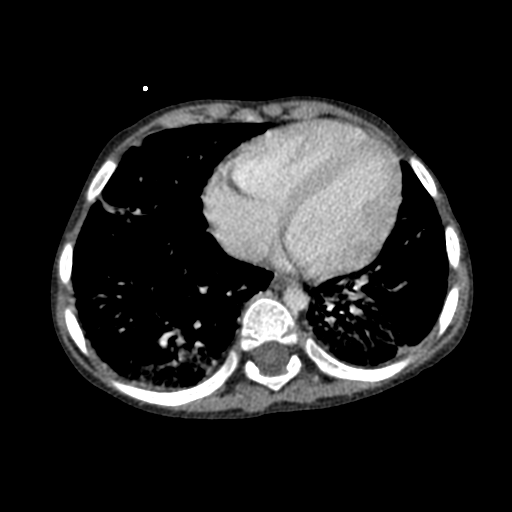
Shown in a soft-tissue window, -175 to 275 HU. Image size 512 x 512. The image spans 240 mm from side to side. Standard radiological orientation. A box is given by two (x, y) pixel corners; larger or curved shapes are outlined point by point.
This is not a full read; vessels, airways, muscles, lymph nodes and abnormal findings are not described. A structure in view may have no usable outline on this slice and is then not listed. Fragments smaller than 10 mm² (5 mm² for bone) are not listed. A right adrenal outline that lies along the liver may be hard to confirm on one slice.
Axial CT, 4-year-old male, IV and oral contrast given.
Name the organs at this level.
Spinal canal, right lung, left lung, heart and esophagus.
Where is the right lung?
Outline (208, 124) (260, 124) (264, 128) (260, 133) (240, 138) (220, 158) (205, 179) (199, 199) (206, 224) (204, 231) (221, 250) (230, 258) (271, 273) (271, 278) (265, 288) (258, 289) (246, 299) (234, 300) (237, 314) (229, 324) (234, 326) (233, 335) (214, 355) (204, 375) (195, 384) (175, 387) (157, 384) (143, 377) (124, 377) (110, 367) (94, 345) (106, 324) (94, 317) (81, 315) (78, 308) (80, 298) (74, 289) (74, 249) (90, 209) (96, 203) (108, 214) (123, 217) (127, 224) (132, 223) (131, 217) (152, 215) (137, 206) (115, 205) (104, 197) (106, 185) (131, 148) (141, 148) (149, 136) (165, 130) with a hole (130, 277) (134, 278) (133, 288) (128, 284) (115, 284) (117, 279) with a hole (244, 281) (248, 286) (246, 290) (235, 292) (231, 298) (225, 295) (230, 287) (234, 290) with a hole (197, 282) (211, 286) (205, 296) (194, 292) with a hole (98, 291) (109, 294) (116, 291) (133, 299) (127, 309) (135, 321) (122, 340) (110, 338) (113, 330) (111, 316) (121, 302) (115, 306) (110, 303) (98, 311) (92, 302) (82, 298) with a hole (197, 317) (203, 318) (202, 330) (208, 340) (195, 352) (186, 344) (179, 346) (173, 340) (164, 347) (150, 346) (141, 340) (142, 337) (156, 337) (163, 319) (168, 319) (171, 326) (182, 326).
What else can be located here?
Spinal canal: (255, 342)-(288, 373)
Left lung: (338, 338)-(354, 343); outline (404, 164) (411, 169) (435, 206) (443, 229) (447, 258) (441, 306) (430, 329) (416, 343) (409, 343) (403, 338) (400, 330) (380, 309) (377, 300) (366, 291) (371, 278) (382, 268) (377, 260) (399, 219) (398, 212) (404, 200) with a hole (404, 279) (408, 284) (395, 293) (379, 286) (383, 282) (392, 287)
Heart: outline (314, 119) (351, 124) (387, 143) (397, 156) (400, 172) (399, 204) (377, 252) (362, 267) (323, 280) (293, 277) (230, 253) (214, 234) (203, 207) (203, 195) (212, 175) (238, 148) (277, 128)
Esophagus: (272, 275)-(288, 291)
Bones: (59, 244)-(71, 282); (65, 309)-(86, 352); outline (108, 161) (112, 162) (115, 166) (100, 191) (93, 198) (89, 199) (88, 192) (90, 186) (98, 172); outline (232, 353) (237, 357) (237, 365) (223, 382) (209, 394) (184, 404) (163, 405) (152, 403) (134, 397) (122, 391) (114, 384) (118, 383) (143, 390) (168, 393) (189, 389) (201, 384) (219, 371) (229, 355); (241, 298)-(296, 349); outline (294, 355) (299, 360) (299, 369) (293, 376) (277, 389) (274, 389) (267, 384) (261, 383) (249, 377) (246, 372) (246, 364) (249, 361) (253, 363) (258, 369) (258, 372) (262, 376) (274, 377) (284, 375) (288, 372) (286, 367) (290, 359); outline (308, 339) (310, 339) (318, 348) (338, 362) (354, 368) (373, 370) (384, 368) (406, 360) (407, 362) (403, 367) (389, 377) (377, 381) (363, 381) (342, 378) (332, 375) (319, 367) (306, 349) (306, 342); (411, 159)-(436, 195); outline (454, 288) (457, 288) (458, 294) (455, 310) (451, 320) (444, 330) (440, 333) (440, 316) (448, 295); (446, 227)-(459, 266)
Skin surface: outline (288, 96) (330, 98) (374, 114) (401, 137) (432, 175) (461, 232) (471, 265) (471, 311) (461, 338) (445, 356) (413, 377) (363, 399) (319, 409) (238, 419) (181, 418) (144, 411) (97, 387) (75, 367) (58, 338) (52, 318) (51, 285) (58, 251) (98, 157) (118, 134) (175, 104) (195, 100) (253, 101)